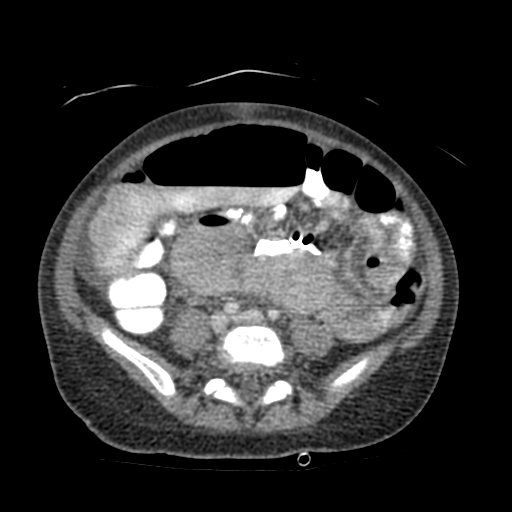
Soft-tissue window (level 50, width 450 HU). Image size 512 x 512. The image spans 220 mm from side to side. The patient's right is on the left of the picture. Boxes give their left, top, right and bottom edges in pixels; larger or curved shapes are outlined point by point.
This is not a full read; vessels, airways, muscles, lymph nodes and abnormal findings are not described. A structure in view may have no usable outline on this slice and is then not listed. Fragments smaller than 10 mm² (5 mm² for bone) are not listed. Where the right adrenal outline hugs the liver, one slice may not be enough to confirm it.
CT, axial slice, boy, 2 years old, with intravenous and oral contrast.
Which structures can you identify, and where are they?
| Label | Position |
|---|---|
| Small bowel | outline (310, 141) (349, 150) (385, 174) (395, 186) (419, 236) (426, 272) (425, 290) (419, 305) (405, 322) (364, 343) (349, 345) (336, 340) (317, 317) (331, 305) (336, 284) (334, 271) (324, 260) (305, 248) (271, 255) (255, 253) (248, 228) (226, 211) (232, 207) (275, 209) (295, 197) (306, 181) (305, 150); area 37.8 cm² |
| Large bowel | outline (234, 123) (283, 126) (307, 135) (303, 149) (305, 176) (294, 195) (272, 207) (230, 205) (223, 211) (246, 229) (255, 256) (273, 257) (303, 250) (321, 261) (333, 275) (328, 305) (310, 315) (295, 315) (245, 292) (235, 291) (217, 297) (187, 295) (170, 302) (165, 322) (157, 330) (141, 335) (123, 330) (116, 324) (103, 296) (81, 278) (75, 266) (77, 249) (94, 208) (121, 174) (137, 167) (160, 145); area 62.9 cm² |
| Bone | outline (105, 329) (108, 329) (127, 346) (162, 368) (169, 375) (173, 384) (174, 392) (171, 395) (163, 394) (132, 361) (107, 344) (102, 337) (102, 332); left=204, top=378, right=237, bottom=403; left=223, top=326, right=283, bottom=365; left=263, top=380, right=291, bottom=403; left=333, top=359, right=366, bottom=386 |
| Body surface (skin) | outline (207, 103) (273, 104) (330, 118) (358, 133) (386, 154) (415, 182) (437, 212) (449, 237) (457, 267) (455, 324) (431, 395) (418, 414) (391, 437) (351, 451) (268, 460) (195, 460) (137, 454) (112, 447) (98, 438) (60, 394) (44, 340) (37, 295) (40, 259) (56, 216) (84, 176) (127, 136) (167, 113) |